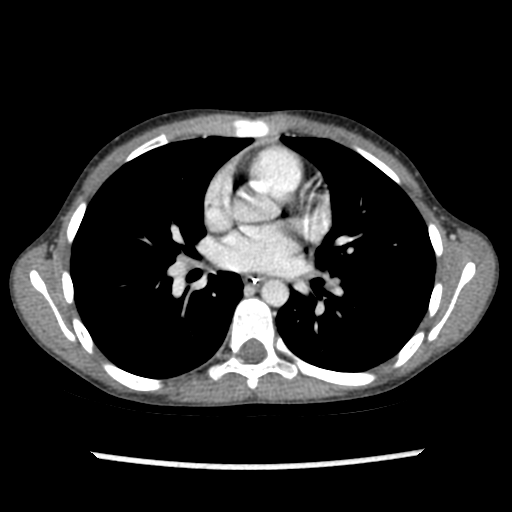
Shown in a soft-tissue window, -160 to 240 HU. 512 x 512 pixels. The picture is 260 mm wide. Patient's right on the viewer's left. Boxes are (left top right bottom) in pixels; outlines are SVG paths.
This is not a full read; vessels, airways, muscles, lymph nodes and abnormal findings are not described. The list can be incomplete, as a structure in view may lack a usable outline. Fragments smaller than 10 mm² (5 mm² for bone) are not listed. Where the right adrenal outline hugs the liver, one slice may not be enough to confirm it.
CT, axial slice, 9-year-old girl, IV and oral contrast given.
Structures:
- Vertebral canal: (239 339 265 363)
- Right lung: outline M209 136L248 138L250 143L219 167L207 185L203 195L205 233L194 244L199 256L191 257L180 252L165 273L171 279V294L176 299L186 290L187 298L193 291L200 290L207 284L209 275L220 271L239 276L243 284L242 295L233 310L223 341L206 361L171 377H144L112 362L97 346L84 324L74 299L70 272L72 244L92 198L119 168L160 146Z with a hole M173 222L180 228L183 244L171 238L169 226Z; (186 268 201 281); area 72.3 cm²
- Left lung: outline M284 136L327 138L353 150L408 195L427 227L435 256L434 282L427 310L397 353L369 369L336 371L309 363L288 348L277 330V312L287 301L291 290L306 295L311 291L310 281L321 278L327 291L336 296L343 292L338 279L315 265L316 249L332 224L330 193L321 173L285 145L281 139Z with a hole M319 300L323 302L324 310L317 315L314 310Z; area 60.2 cm²
- Heart: outline M263 142H280L305 158L321 174L329 193L331 227L315 247L310 269L290 278L217 267L196 248V244L207 235L204 206L212 178L239 152Z; area 36.0 cm²
- Esophagus: (245 274 263 286)
- Bone: outline M33 270L37 272L44 283L47 293L60 315L64 325L73 334L74 338L72 340L69 339L63 332L48 300L40 291L33 286L30 279V273Z; (62 272 73 302); (67 204 85 240); (73 319 92 352); outline M106 365L113 366L135 376L156 380L159 386L156 389L152 390L133 389L112 377L107 372L105 368Z; outline M161 135L165 136L167 141L165 143L156 145L130 159L127 158L133 151Z; outline M250 299L262 302L269 309L273 329L272 347L278 358L295 366L297 371L291 378L285 377L276 371H268L257 378L254 387H250L247 381L248 378L236 371H228L216 379L210 375L212 368L221 366L231 358H235L241 364L255 365L261 363L268 356L263 343L255 337H250L244 341L235 352L231 347L236 310L244 300Z; (235 120 267 136); (276 339 289 353); outline M297 359L317 368L334 372L369 374L373 377V379L368 383L362 385H342L329 382L304 373L299 368L297 364Z; outline M358 149L367 152L385 164L397 176L399 181H396L389 176L366 158L358 151Z; outline M419 333L423 334L421 343L417 349L401 365L397 366L396 363L398 361L400 351L415 335Z; outline M469 262L473 263L475 266L474 274L462 286L457 294L453 307L446 320L440 328L437 335L430 340L428 336L432 329L441 321L448 310L456 292L463 269Z; (429 224 442 255); (429 284 442 315)
- Body surface (skin): outline M187 109L323 111L358 122L393 144L414 165L439 202L480 231L495 251L497 285L478 324L452 350L397 387L369 397L330 403L233 407L148 405L110 395L64 366L38 345L16 313L10 294L14 263L49 225L85 167L107 143L150 118Z